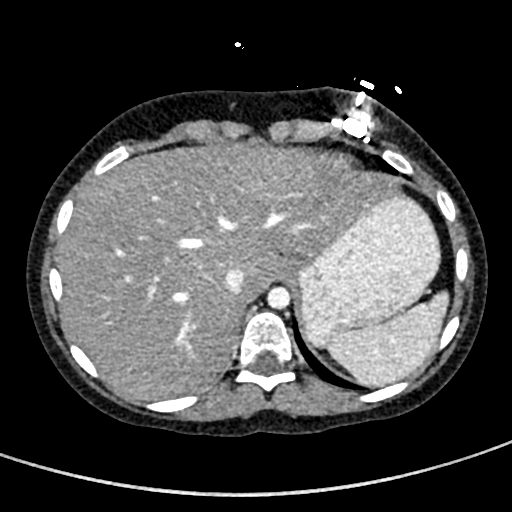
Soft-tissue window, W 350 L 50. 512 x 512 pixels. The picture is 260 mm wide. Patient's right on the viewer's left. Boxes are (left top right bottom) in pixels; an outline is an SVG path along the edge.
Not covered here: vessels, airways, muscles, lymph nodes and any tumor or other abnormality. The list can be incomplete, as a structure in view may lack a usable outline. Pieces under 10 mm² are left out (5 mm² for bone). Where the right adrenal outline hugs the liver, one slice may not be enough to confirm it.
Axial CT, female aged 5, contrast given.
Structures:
| Label | Position |
|---|---|
| Spinal canal | outline M266 349L273 351L280 363L279 369L270 375H263L257 372L253 366L257 355L261 351Z |
| Left lung | outline M301 343L325 368L344 381L345 384L344 385L332 383L322 378L306 360L302 350Z |
| Heart | (320 152 353 166) |
| Liver | outline M240 145L306 147L335 168H355L394 176L402 192H391L371 204L333 236L292 278L272 281L263 288L244 308L229 356L217 376L203 390L155 401L132 396L101 371L70 329L62 281L63 245L70 219L85 193L106 173L128 160L163 150Z |
| Spleen | outline M442 290L448 292V302L437 337L424 359L407 375L383 385H368L354 377L330 353L328 342L333 337L387 322L428 301Z |
| Stomach | outline M392 194H402L415 200L431 220L440 249L437 271L422 294L408 307L373 325L336 333L325 346L318 347L309 340L304 328L298 275L336 236L373 205Z |
| Skeleton | (49 269 62 299); (57 201 72 232); (71 346 96 376); outline M122 146L128 155L105 171L98 174L96 173V167L104 157Z; outline M184 397H194L196 399L192 404L187 407L175 411H158L148 407L150 404L157 402L180 399Z; outline M242 371H247L255 375H261L264 377L291 372L294 375V378L289 381L279 382L269 390H267L255 382L238 381L236 379Z; outline M266 312L277 316L282 322L290 343V357L289 359L280 360L278 353L272 349L264 347L256 353L249 362L243 364L240 356L242 353L241 344L244 339L246 328L253 317Z; outline M399 383H405L406 385L402 390L389 397L377 401H365L361 399L363 396Z; (383 151 411 172); (437 192 455 220); (440 317 458 347); (456 249 467 279) |
| Outer skin contour | outline M317 87L362 91L384 104L430 145L467 195L485 244L487 291L479 329L460 367L431 398L406 413L308 436L259 433L234 439L192 437L124 423L91 405L67 383L46 353L28 304L26 262L29 243L40 207L57 176L102 127L147 100L196 90L272 91Z |